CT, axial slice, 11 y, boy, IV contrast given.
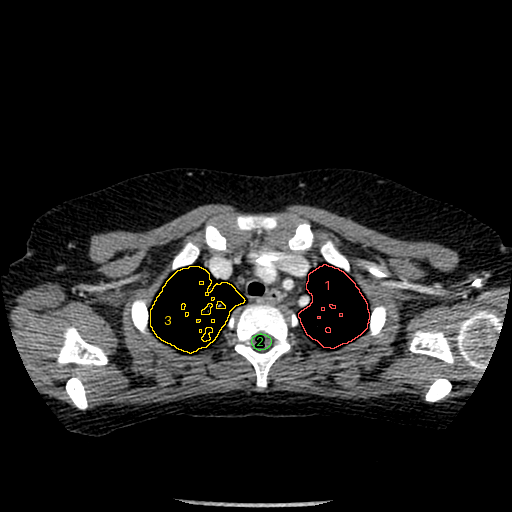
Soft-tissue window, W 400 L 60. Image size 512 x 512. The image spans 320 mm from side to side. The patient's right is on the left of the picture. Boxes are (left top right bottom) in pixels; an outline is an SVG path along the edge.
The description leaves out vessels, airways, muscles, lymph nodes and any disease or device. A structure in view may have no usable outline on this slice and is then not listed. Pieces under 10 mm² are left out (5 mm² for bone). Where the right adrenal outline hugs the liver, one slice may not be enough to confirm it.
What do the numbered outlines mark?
1: left lung
2: spinal canal
3: right lung
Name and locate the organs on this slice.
| Structure | Location |
|---|---|
| Right lung | outline M189 266H199L209 273L211 283L208 292L216 283L227 282L245 300L229 312L225 324L212 342L191 353L161 340L150 326V309L162 287L177 270Z with a hole M207 327L212 331L208 333L210 338L204 341L201 338Z |
| Spinal canal | outline M260 333L270 337L271 343L267 348L258 350L254 348L252 345L251 339L253 336Z |
| Esophagus | outline M274 287L280 288L286 296L279 304L276 305H272L267 301V294L269 290Z |
| Left lung | outline M323 264L338 268L355 283L367 303L369 312L367 328L351 341L334 348L323 347L307 335L298 317V313L312 301V296L306 289L308 274Z |
| Bones | outline M71 328H74L79 336L87 344L98 348L106 358V363L102 365H97L94 363H77L73 361L60 363L58 361L59 355L62 348L65 345L66 333Z; outline M72 378L78 379L83 386L87 403L85 407L82 408L77 406L66 390V384Z; outline M137 302L144 304L147 310V319L142 329H139L134 324L132 319V307Z; outline M188 244H192L197 248V256L190 263L178 267H173L172 264L174 260Z; outline M209 226L214 227L225 239L224 249H216L208 244L206 240V229Z; outline M257 306H268L279 312L287 327L285 341L289 345L288 350L277 357L270 366L264 386L258 385L256 371L251 362L236 350V346L242 345L259 354H264L281 343L278 339L263 330L257 331L245 340H241L238 337L237 327L240 317L247 309Z; outline M240 217L272 218L275 222V225L269 228L260 225L249 229H242L238 224V219Z; outline M301 224H307L309 226L312 236L311 243L308 247L304 249H292L289 246V241L295 235L296 229Z; (292 315 297 325); outline M328 242L347 261L349 265L347 268H344L333 263L327 257L324 256L322 253V247Z; outline M377 308L383 309L385 313V320L380 330L377 333H374L372 331L370 321L373 311Z; outline M423 332H428L432 334L441 333L443 335L453 359L450 363L438 357L411 350L410 347L414 338L418 333Z; outline M441 378L447 380L451 385L449 391L439 399L434 401L428 400L426 398V394L430 387L436 380Z; outline M481 312L493 315L497 319L499 327L497 330L495 345L489 353L483 366L479 367L473 365L468 357L465 355L462 356L459 353L458 337L462 325L468 316L471 314H479Z |
| Skin surface | outline M181 167L247 175H275L322 168L362 170L460 208L510 244V299L499 334L479 380L454 416L443 426L435 428L351 415H177L96 437L68 428L42 396L22 360L1 297V277L23 252L36 220L54 206L134 176Z |